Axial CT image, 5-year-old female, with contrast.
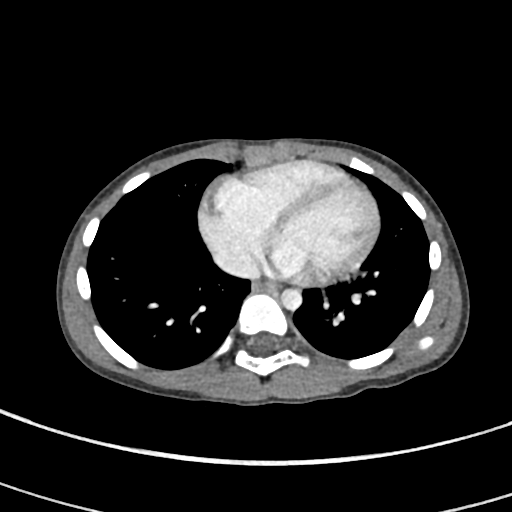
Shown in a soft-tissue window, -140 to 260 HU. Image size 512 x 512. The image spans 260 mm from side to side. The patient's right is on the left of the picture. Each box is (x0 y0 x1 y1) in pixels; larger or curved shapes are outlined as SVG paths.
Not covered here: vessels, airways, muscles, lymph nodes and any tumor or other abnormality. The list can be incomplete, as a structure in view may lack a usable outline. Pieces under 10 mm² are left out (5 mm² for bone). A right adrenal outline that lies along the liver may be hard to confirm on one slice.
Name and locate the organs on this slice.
| Structure | Location |
|---|---|
| Right lung | outline M193 160H214L229 166L213 176L203 188L195 210V228L214 266L228 276L248 281L249 290L241 298L235 322L207 356L190 365L165 369L139 361L102 326L92 302L88 257L100 223L127 194L147 180Z with a hole M149 301H158L160 306L146 310L143 307Z with a hole M201 303L208 309L194 321L202 329L197 334L189 328L187 321Z with a hole M171 314L178 320L167 328L163 322Z |
| Heart | outline M290 160L320 162L349 174L367 188L376 204L380 223L371 248L353 273L334 283L298 286L273 279L233 275L217 264L200 231V201L217 177L243 174Z |
| Esophagus | (252 282 277 296) |
| Spinal canal | (254 336 272 354) |
| Left lung | outline M357 173L372 176L390 188L419 219L427 239L429 276L413 316L383 348L360 357H339L315 347L294 322V315L304 303V293L308 290L319 293L321 309L326 312L330 308V289L349 286L368 276L373 280L380 276L379 269L364 268L363 264L382 232V212L374 192Z with a hole M367 287H374L378 294L359 306H353L349 295Z with a hole M339 305L346 308V314L356 323L355 326L347 320L333 328L330 322L321 320L330 317Z |
| Bones | (76 267 90 298); (83 218 98 245); outline M94 326L99 327L120 348L128 354L136 362V366L134 368L128 367L111 355L102 345L95 334Z; (122 172 149 192); (217 337 231 354); outline M241 350H243L249 356L255 358H266L284 350H289L297 356L306 358L308 362L307 365H303L297 362L287 363L264 375L256 373L236 363V356Z; (239 294 286 335); outline M389 348L392 350L391 354L385 360L375 366L365 369H356L351 367L349 364L352 360L363 358Z; (350 158 373 173); (403 192 425 218); (414 290 433 325); (420 337 432 348); (429 241 441 269) |
| Skin surface | outline M272 138L338 140L369 148L396 162L426 190L449 227L467 281L468 322L454 354L439 367L391 387L339 399L259 407L160 397L111 381L88 368L66 341L56 301L62 252L86 207L117 176L160 150L203 140Z |